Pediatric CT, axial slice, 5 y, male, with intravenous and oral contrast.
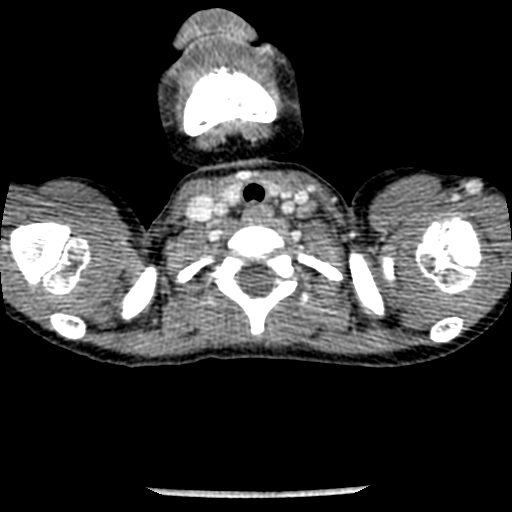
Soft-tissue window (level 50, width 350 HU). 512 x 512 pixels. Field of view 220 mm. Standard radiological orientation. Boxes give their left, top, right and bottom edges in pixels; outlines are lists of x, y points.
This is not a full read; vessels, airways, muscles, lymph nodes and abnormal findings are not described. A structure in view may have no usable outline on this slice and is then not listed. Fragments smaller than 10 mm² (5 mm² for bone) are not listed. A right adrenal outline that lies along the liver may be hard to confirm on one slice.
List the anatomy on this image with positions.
- Spinal canal: left=238, top=266, right=274, bottom=295
- Esophagus: left=244, top=203, right=274, bottom=220
- Bones: outline (36, 223) (67, 226) (70, 231) (68, 239) (85, 240) (89, 248) (88, 267) (78, 282) (66, 293) (55, 295) (48, 292) (44, 287) (42, 276) (36, 283) (30, 283) (13, 256) (10, 247) (13, 231) (20, 226); left=51, top=313, right=85, bottom=338; outline (149, 267) (152, 267) (155, 271) (155, 283) (153, 293) (149, 301) (140, 311) (129, 318) (125, 318) (122, 315) (124, 298) (141, 274); left=178, top=257, right=212, bottom=282; outline (222, 67) (229, 74) (241, 73) (258, 83) (273, 100) (276, 108) (275, 117) (269, 122) (243, 121) (237, 117) (219, 122) (200, 134) (190, 135) (184, 129) (183, 118) (192, 89) (200, 78) (211, 72) (216, 73) (216, 70); outline (228, 256) (237, 258) (242, 262) (234, 274) (233, 279) (240, 290) (250, 299) (267, 297) (279, 285) (277, 280) (294, 280) (296, 282) (293, 291) (280, 299) (266, 314) (263, 322) (263, 330) (258, 334) (252, 333) (249, 318) (243, 308) (218, 287) (216, 282) (217, 278) (212, 275) (216, 268) (220, 266); left=228, top=226, right=283, bottom=257; left=267, top=254, right=293, bottom=277; left=298, top=253, right=341, bottom=280; outline (352, 254) (360, 255) (366, 263) (375, 286) (378, 290) (378, 293) (381, 297) (383, 311) (380, 314) (374, 312) (365, 306) (357, 294) (350, 269) (349, 261); left=383, top=257, right=393, bottom=279; outline (456, 217) (471, 226) (479, 245) (481, 258) (477, 265) (465, 267) (475, 272) (471, 283) (465, 289) (449, 293) (443, 291) (424, 274) (418, 266) (415, 253) (433, 222) (442, 224); left=431, top=317, right=462, bottom=341
- Skin surface: outline (208, 9) (222, 9) (237, 15) (289, 61) (297, 81) (303, 118) (299, 157) (335, 187) (352, 190) (385, 170) (414, 167) (474, 176) (488, 182) (501, 194) (510, 207) (510, 302) (488, 329) (448, 355) (398, 367) (358, 367) (278, 359) (215, 359) (180, 365) (130, 367) (96, 361) (56, 346) (23, 326) (7, 311) (1, 303) (1, 206) (13, 189) (53, 178) (81, 177) (110, 188) (145, 216) (155, 213) (166, 201) (177, 181) (179, 169) (162, 130) (159, 87) (185, 24) (196, 13)